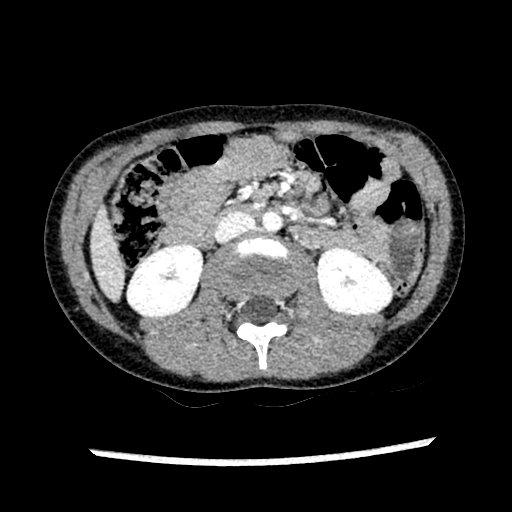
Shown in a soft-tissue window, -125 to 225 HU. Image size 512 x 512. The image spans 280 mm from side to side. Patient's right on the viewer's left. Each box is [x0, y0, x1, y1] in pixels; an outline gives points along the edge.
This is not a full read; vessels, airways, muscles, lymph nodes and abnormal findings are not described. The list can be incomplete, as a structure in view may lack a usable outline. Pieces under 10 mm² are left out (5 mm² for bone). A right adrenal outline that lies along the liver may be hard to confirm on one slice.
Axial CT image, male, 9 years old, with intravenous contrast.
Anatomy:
| Organ or tissue | Where |
|---|---|
| Liver | outline 101,204 105,211 123,275 121,293 117,302 109,298 100,287 91,256 90,240 92,227 96,212 |
| Large bowel | outline 207,133 220,133 226,137 227,145 221,157 215,163 181,173 159,191 156,199 162,226 158,234 159,244 132,270 127,269 114,239 108,208 109,198 121,173 135,160 181,138; outline 421,244 425,246 425,255 416,282 409,293 401,297 397,296 394,292 395,287 411,274 416,262 418,247 |
| Right kidney | outline 175,245 194,246 201,252 201,274 190,301 181,310 168,315 152,317 138,313 129,305 126,297 135,270 155,251 |
| Small bowel | outline 271,129 349,134 382,148 398,162 420,192 424,219 425,236 415,246 411,269 406,276 393,285 372,261 351,249 339,246 314,249 299,242 289,233 290,224 335,230 338,220 331,215 312,215 300,207 276,200 250,199 260,183 258,180 240,183 232,191 216,210 198,243 164,244 160,241 164,227 158,204 160,192 184,173 218,163 237,134 |
| Duodenum | outline 231,206 244,206 251,208 255,210 259,216 254,217 241,210 232,210 225,213 219,218 215,225 212,236 212,245 209,248 202,245 202,239 216,214 224,208 |
| Vertebral canal | [240, 294, 276, 324] |
| Left kidney | outline 334,248 357,254 381,272 392,290 391,297 385,306 377,311 365,313 346,313 328,306 319,288 317,267 320,257 |
| Bone | [237, 238, 286, 256]; outline 270,322 282,324 286,327 286,330 280,336 273,336 270,338 266,349 266,367 265,369 261,369 259,366 259,358 255,346 249,341 239,337 237,334 237,330 243,323 250,323 255,326 262,327 |
| Body surface (skin) | outline 220,104 325,104 352,108 411,124 425,133 441,151 456,180 463,205 461,266 453,292 439,316 398,359 361,379 324,389 262,387 226,393 188,392 151,383 120,369 97,352 69,321 52,290 44,255 48,207 65,169 86,145 107,132 178,110 |